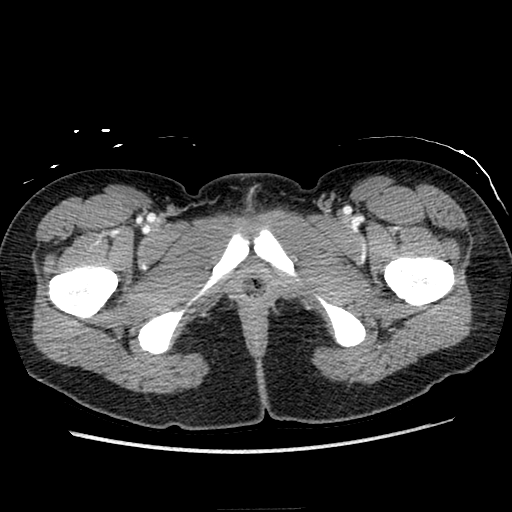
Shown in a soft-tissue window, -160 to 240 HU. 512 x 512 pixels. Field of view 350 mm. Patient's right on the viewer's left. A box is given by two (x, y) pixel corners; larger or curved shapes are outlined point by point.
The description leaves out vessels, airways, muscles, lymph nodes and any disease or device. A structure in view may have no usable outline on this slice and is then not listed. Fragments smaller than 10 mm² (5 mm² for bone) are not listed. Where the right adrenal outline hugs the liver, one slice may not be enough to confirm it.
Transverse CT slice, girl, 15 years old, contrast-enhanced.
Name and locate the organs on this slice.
- Rectum: (245, 303)-(264, 345)
- Uterus and cervix: (239, 274)-(268, 300)
- Right proximal femur: (50, 268)-(117, 316)
- Left proximal femur: (385, 258)-(452, 304)
- Other bones: outline (182, 310) (183, 311) (181, 317) (172, 333) (167, 349) (160, 353) (152, 353) (147, 350) (144, 350) (139, 344) (138, 339) (140, 330) (143, 326) (155, 317) (162, 314); outline (235, 234) (239, 234) (248, 242) (248, 252) (246, 256) (227, 273) (199, 294) (212, 276) (214, 266) (221, 259) (227, 245); outline (264, 229) (270, 232) (292, 262) (294, 275) (291, 275) (277, 268) (269, 261) (262, 258) (256, 253) (254, 249) (254, 240); outline (318, 298) (321, 298) (328, 304) (340, 307) (355, 317) (365, 330) (364, 338) (359, 343) (351, 346) (344, 346) (339, 343) (335, 337) (331, 320)
- Skin surface: outline (397, 159) (428, 162) (459, 177) (484, 200) (510, 243) (510, 296) (501, 326) (489, 354) (469, 371) (446, 379) (402, 405) (351, 421) (301, 424) (268, 418) (246, 427) (190, 431) (146, 429) (92, 411) (42, 384) (26, 367) (1, 296) (0, 242) (21, 207) (55, 179) (84, 170) (118, 168) (158, 174) (188, 190) (196, 190) (221, 176) (246, 172) (276, 174) (310, 186) (342, 166)